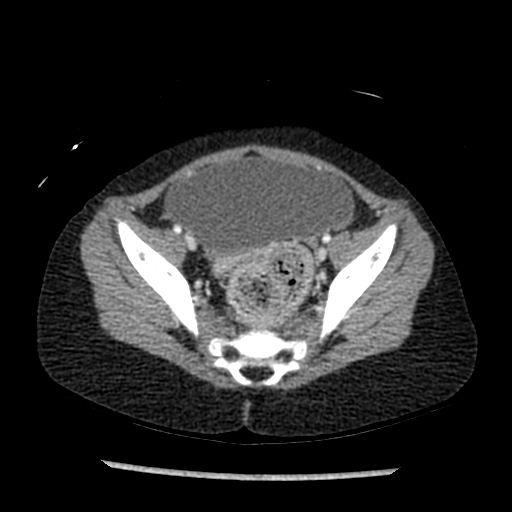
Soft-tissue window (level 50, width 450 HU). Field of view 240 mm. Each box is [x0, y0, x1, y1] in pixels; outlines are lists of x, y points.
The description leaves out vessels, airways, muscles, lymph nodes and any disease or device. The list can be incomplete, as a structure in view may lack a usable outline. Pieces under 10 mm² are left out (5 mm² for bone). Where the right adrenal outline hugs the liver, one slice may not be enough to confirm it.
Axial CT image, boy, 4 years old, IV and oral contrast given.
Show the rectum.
Outline 278,242 302,244 312,251 313,269 309,288 282,323 272,327 253,327 234,315 226,297 228,278 235,267 263,248; area 12.4 cm².
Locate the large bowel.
Outline 251,250 254,251 233,265 222,277 218,278 215,275 212,269 212,264 208,253 209,251 223,256 234,256; area 1.3 cm².
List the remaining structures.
- Bladder: outline 251,156 337,176 349,190 352,203 350,220 341,227 306,231 240,251 223,252 202,243 167,215 164,196 171,184 214,164; area 28.5 cm²
- Bone: outline 120,222 124,222 143,242 159,253 182,275 188,285 191,297 195,297 191,301 197,323 197,334 176,316 162,297 133,266 122,245 118,229; outline 265,330 273,333 284,342 305,342 305,354 300,359 294,358 292,348 282,348 273,355 274,361 278,364 286,365 292,361 296,362 299,366 297,369 288,370 274,384 267,384 264,382 274,374 274,369 271,365 242,365 238,371 250,382 243,384 237,381 227,368 214,364 220,356 212,354 209,349 213,339 217,338 225,342 231,342 252,331 262,332 with a hole 224,343 233,345 242,354 236,362 228,363 220,357 221,346; outline 390,225 395,226 395,236 389,257 383,268 350,306 346,312 347,317 341,319 333,329 321,337 324,309 330,286 335,277 367,249
- Body surface (skin): outline 248,127 295,127 335,139 387,169 420,203 451,257 476,333 473,369 455,394 437,405 402,417 331,435 201,434 159,427 114,412 72,393 48,375 36,344 37,306 51,250 70,219 115,177 152,154 207,132